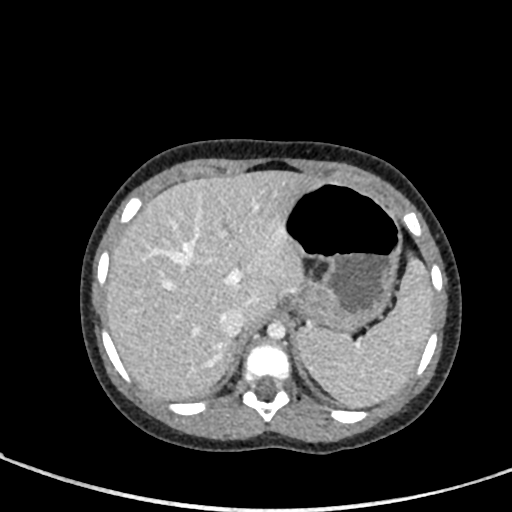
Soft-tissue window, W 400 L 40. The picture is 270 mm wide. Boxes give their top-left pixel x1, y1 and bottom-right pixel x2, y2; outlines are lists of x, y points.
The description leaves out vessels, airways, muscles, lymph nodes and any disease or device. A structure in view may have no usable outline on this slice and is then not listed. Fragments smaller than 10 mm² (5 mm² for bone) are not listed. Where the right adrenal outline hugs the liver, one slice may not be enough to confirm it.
Pediatric CT, axial slice, 4 y, girl, with contrast.
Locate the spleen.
Outline [407, 250, 412, 250, 426, 268, 431, 286, 431, 317, 419, 363, 406, 386, 389, 399, 365, 407, 345, 405, 330, 394, 308, 368, 345, 360, 360, 350, 364, 337, 396, 306].
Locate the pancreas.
Outline [312, 327, 324, 328, 343, 337, 350, 342, 352, 347, 351, 352, 346, 357, 333, 361, 320, 363, 308, 363, 304, 361, 298, 345, 298, 332, 302, 328, 307, 329]; x1=304 y1=289 x2=319 y2=303.
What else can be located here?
Spinal canal: x1=256 y1=378 x2=275 y2=398
Liver: outline [258, 171, 295, 172, 323, 179, 317, 186, 303, 192, 283, 219, 283, 230, 303, 263, 302, 281, 282, 289, 278, 293, 278, 304, 256, 319, 247, 321, 238, 308, 228, 309, 220, 316, 219, 322, 234, 346, 225, 373, 213, 386, 182, 397, 166, 397, 142, 388, 131, 377, 114, 343, 108, 322, 110, 269, 120, 239, 154, 198, 177, 184]
Stomach: outline [327, 182, 349, 186, 379, 202, 395, 218, 401, 233, 401, 246, 387, 303, 376, 316, 353, 332, 335, 330, 309, 320, 306, 309, 320, 302, 330, 266, 318, 257, 303, 255, 285, 226, 295, 203]
Bones: x1=98 y1=253 x2=108 y2=282; outline [104, 332, 109, 336, 112, 341, 119, 360, 129, 380, 125, 379, 121, 375, 109, 358, 103, 343]; x1=122 y1=198 x2=141 y2=221; x1=170 y1=403 x2=204 y2=415; outline [281, 391, 283, 391, 286, 394, 288, 401, 278, 408, 268, 421, 265, 420, 256, 409, 250, 407, 243, 401, 244, 395, 248, 392, 251, 392, 254, 394, 258, 401, 270, 403]; outline [262, 346, 270, 346, 273, 348, 277, 348, 285, 355, 288, 364, 286, 373, 287, 375, 285, 377, 280, 378, 268, 373, 262, 375, 248, 373, 248, 357, 255, 348]; x1=331 y1=410 x2=365 y2=423; x1=404 y1=213 x2=420 y2=235; x1=418 y1=334 x2=436 y2=373; x1=431 y1=266 x2=442 y2=289
Skin surface: outline [234, 138, 325, 142, 371, 154, 403, 174, 438, 220, 451, 247, 459, 275, 459, 341, 451, 368, 438, 393, 416, 419, 400, 430, 366, 445, 328, 455, 309, 455, 285, 449, 203, 453, 168, 443, 140, 429, 118, 410, 98, 381, 82, 334, 80, 278, 85, 250, 100, 215, 128, 177, 157, 154, 190, 142]